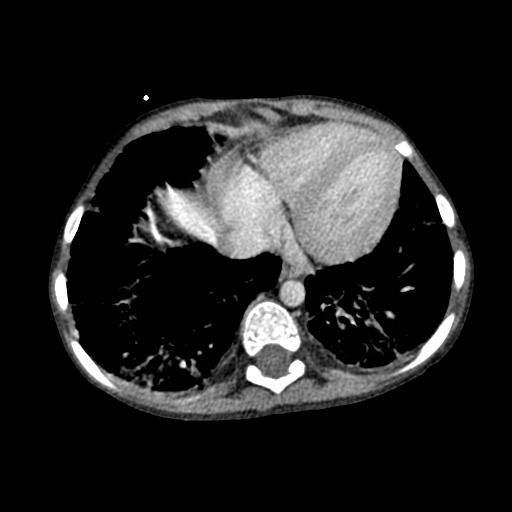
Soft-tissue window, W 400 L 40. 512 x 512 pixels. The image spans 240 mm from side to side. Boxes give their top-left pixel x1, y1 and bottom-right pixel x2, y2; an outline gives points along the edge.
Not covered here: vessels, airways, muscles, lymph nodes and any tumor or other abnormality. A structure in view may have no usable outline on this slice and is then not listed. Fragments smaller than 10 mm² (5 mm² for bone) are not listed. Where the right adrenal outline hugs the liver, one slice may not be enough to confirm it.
CT, axial slice, 4 y, male, with intravenous and oral contrast.
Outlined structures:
Right lung: outline [171, 128, 202, 132, 208, 140, 207, 148, 200, 164, 193, 168, 193, 177, 184, 183, 171, 183, 162, 176, 162, 182, 156, 182, 144, 194, 121, 246, 131, 247, 132, 251, 115, 275, 115, 285, 97, 307, 106, 305, 105, 309, 112, 310, 114, 314, 129, 311, 136, 315, 135, 304, 144, 294, 137, 289, 154, 275, 164, 261, 161, 259, 148, 273, 140, 273, 141, 268, 160, 255, 167, 259, 173, 250, 182, 251, 202, 245, 229, 260, 250, 260, 269, 254, 279, 261, 279, 272, 272, 285, 261, 278, 264, 271, 256, 268, 241, 282, 243, 291, 230, 293, 233, 302, 238, 306, 242, 303, 244, 307, 239, 320, 229, 331, 229, 344, 208, 377, 199, 385, 177, 391, 154, 389, 148, 381, 141, 383, 121, 377, 104, 366, 82, 343, 82, 336, 91, 328, 89, 322, 95, 320, 99, 313, 92, 313, 85, 301, 72, 301, 68, 295, 72, 244, 80, 223, 86, 213, 104, 215, 100, 204, 94, 201, 102, 179, 111, 173, 117, 158, 129, 144]
Heart: outline [332, 121, 346, 122, 383, 136, 398, 155, 401, 165, 398, 195, 377, 243, 358, 257, 331, 263, 274, 250, 261, 250, 245, 258, 235, 257, 226, 241, 221, 219, 224, 191, 234, 169, 251, 155, 287, 136]
Spinal canal: x1=256 y1=345 x2=289 y2=377
Esophagus: x1=283 y1=257 x2=301 y2=278
Left lung: outline [407, 163, 429, 192, 439, 214, 438, 220, 423, 219, 420, 223, 424, 229, 442, 226, 451, 252, 451, 277, 445, 309, 433, 330, 421, 341, 411, 338, 396, 311, 370, 305, 368, 293, 377, 286, 359, 279, 355, 272, 345, 277, 348, 285, 338, 294, 324, 287, 323, 297, 317, 305, 310, 309, 306, 304, 308, 278, 313, 277, 316, 281, 320, 272, 355, 264, 371, 254, 382, 241, 401, 208, 402, 177] with a hole [412, 261, 416, 262, 414, 267, 397, 280, 395, 272] with a hole [406, 284, 416, 288, 402, 294, 397, 291]
Bones: x1=55 y1=274 x2=67 y2=309; x1=64 y1=207 x2=82 y2=241; outline [72, 342, 76, 342, 81, 347, 112, 386, 107, 385, 98, 380, 85, 368, 74, 352]; x1=244 y1=302 x2=299 y2=355; outline [296, 360, 300, 361, 303, 364, 303, 372, 285, 385, 279, 392, 276, 392, 265, 385, 255, 383, 248, 379, 247, 377, 248, 368, 250, 366, 254, 366, 259, 370, 264, 377, 272, 379, 281, 378, 290, 373, 289, 367]; x1=395 y1=142 x2=411 y2=155; outline [451, 315, 453, 316, 453, 320, 446, 336, 439, 346, 425, 359, 412, 367, 403, 370, 418, 357, 426, 343, 437, 331, 442, 323]; x1=437 y1=195 x2=453 y2=226; x1=454 y1=251 x2=465 y2=287
Skin surface: outline [303, 94, 355, 102, 391, 119, 410, 138, 446, 194, 465, 234, 473, 268, 469, 306, 453, 344, 428, 369, 375, 397, 336, 407, 250, 419, 192, 421, 161, 417, 133, 408, 98, 388, 79, 370, 64, 344, 52, 310, 50, 274, 68, 214, 104, 149, 138, 117, 169, 103, 193, 98]